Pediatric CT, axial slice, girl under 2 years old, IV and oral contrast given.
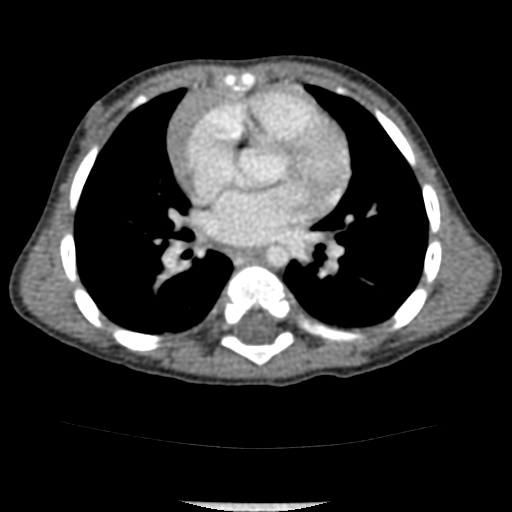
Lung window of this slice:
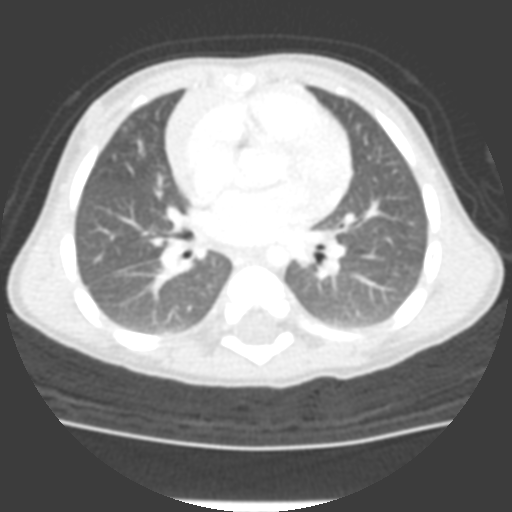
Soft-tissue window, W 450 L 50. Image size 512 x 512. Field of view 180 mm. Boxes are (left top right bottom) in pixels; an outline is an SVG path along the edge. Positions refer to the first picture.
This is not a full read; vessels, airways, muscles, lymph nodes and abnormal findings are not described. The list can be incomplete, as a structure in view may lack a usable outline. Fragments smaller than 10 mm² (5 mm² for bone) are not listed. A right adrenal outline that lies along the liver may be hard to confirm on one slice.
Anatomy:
| Organ or tissue | Where |
|---|---|
| Right lung | outline M176 90H182L183 94L165 126V153L173 180L187 201V207L182 212L169 205L165 210V217L172 224L168 236H157L151 240L155 246L164 247L159 256L160 266L149 289L156 297L168 280L187 272L196 260H203L210 251L224 256L231 264V271L200 320L186 327L143 330L110 318L82 281L76 255V214L96 160L121 123L139 107Z |
| Heart | outline M262 92L298 96L326 113L343 138L348 167L345 186L338 200L305 231L283 241L249 243L217 231L200 213L188 182L187 146L195 125L209 109L235 96Z |
| Esophagus | (234 248 261 263) |
| Spinal canal | outline M255 312L266 314L271 317L276 323L277 330L273 337L267 341H247L243 339L238 333V326L241 320L248 314Z |
| Left lung | outline M311 86L348 98L365 110L403 157L421 194L427 220V239L419 276L397 307L380 320H372L359 311L347 319L314 315L300 302L284 278L293 262L301 268L313 265L314 276L319 281L329 279L334 286L340 271V259L346 253V246L338 241L337 235L348 231L356 221V216L349 211L333 227L319 225L340 203L354 171L346 130L308 89Z with a hole M373 200L378 202L381 213L364 220L363 213Z with a hole M356 273L386 289H370L353 276Z |
| Bones | (60 235 75 280); (70 148 96 207); (75 290 100 326); (115 330 156 351); (137 96 145 103); outline M287 332L291 335V343L260 364L238 353L222 343V340L224 338L234 337L247 346L272 345L281 334Z; outline M253 266H258L277 278L283 287L282 291L284 295L282 299L288 303L289 309L282 317H277L258 303H255L236 322L230 323L225 316L226 305L232 302L227 292L230 282L239 272Z; (226 76 234 84); (244 75 251 83); (304 322 351 339); outline M377 112H380L384 115L401 132L411 148L414 156V161L412 163L400 150L380 122L376 115Z; (395 289 425 327); (423 186 440 230); (425 242 441 281) |
| Skin surface | outline M272 55L311 56L345 65L379 84L402 104L422 132L463 210L497 258L499 282L486 309L453 335L389 365L355 375L322 377L277 386L201 384L145 373L76 349L25 319L10 294L12 271L44 208L68 144L88 111L124 81L163 64L201 58Z |